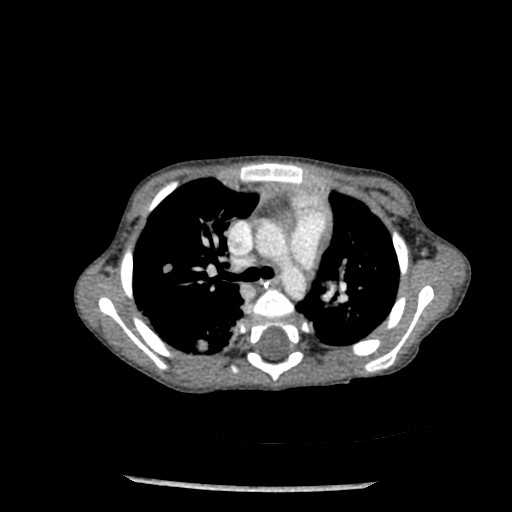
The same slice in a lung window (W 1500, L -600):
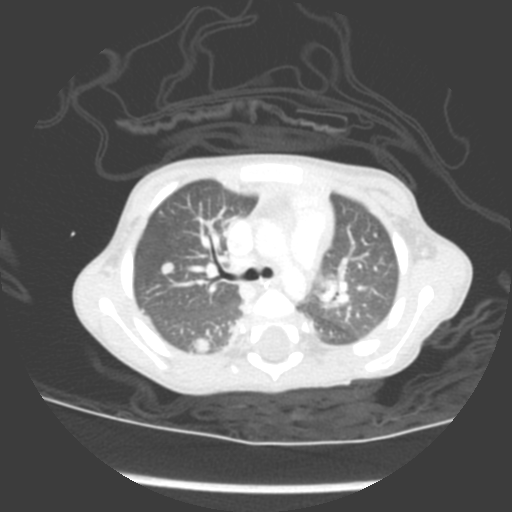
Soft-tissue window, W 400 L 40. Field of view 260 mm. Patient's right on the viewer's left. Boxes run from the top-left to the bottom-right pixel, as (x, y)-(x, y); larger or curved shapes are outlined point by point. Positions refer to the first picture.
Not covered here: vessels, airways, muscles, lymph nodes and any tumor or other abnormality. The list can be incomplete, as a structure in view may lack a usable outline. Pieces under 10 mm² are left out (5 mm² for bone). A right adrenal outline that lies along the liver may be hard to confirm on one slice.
Axial CT image, 3 y, male, with intravenous and oral contrast.
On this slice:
| Structure | Location |
|---|---|
| Spinal canal | outline (267, 328) (277, 328) (281, 330) (286, 336) (288, 342) (287, 351) (282, 357) (278, 359) (267, 359) (260, 352) (259, 340) (263, 332) |
| Right lung | outline (210, 176) (233, 190) (254, 192) (259, 200) (248, 217) (233, 218) (224, 232) (227, 255) (221, 259) (242, 280) (239, 292) (243, 299) (243, 315) (231, 329) (229, 342) (221, 351) (193, 354) (167, 344) (138, 310) (132, 291) (133, 251) (151, 211) (181, 184) with a hole (211, 263) (216, 268) (214, 276) (209, 276) (205, 270); about 39.8 cm² on this slice |
| Left lung | outline (332, 191) (363, 203) (381, 221) (391, 237) (399, 267) (397, 291) (388, 314) (364, 337) (348, 345) (329, 345) (320, 341) (313, 323) (296, 308) (310, 291) (322, 255) (332, 239) (334, 215) (328, 198) with a hole (344, 258) (347, 260) (344, 280) (348, 285) (348, 300) (326, 307) (319, 298) (325, 289) (321, 284) (338, 277) (338, 268); about 23.7 cm² on this slice |
| Esophagus | (258, 278)-(276, 289) |
| Skeleton | outline (103, 297) (107, 298) (112, 303) (116, 314) (125, 327) (163, 363) (165, 367) (160, 368) (134, 342) (124, 329) (110, 315) (104, 313) (100, 309) (99, 301); (121, 253)-(132, 295); outline (137, 319) (153, 332) (161, 342) (167, 352) (167, 355) (162, 355) (158, 353) (147, 343) (136, 327) (135, 321); outline (174, 183) (176, 185) (175, 187) (154, 207) (150, 209) (149, 208) (158, 193) (167, 186); outline (262, 164) (279, 164) (286, 166) (295, 166) (301, 170) (301, 181) (298, 183) (280, 180) (243, 179) (241, 177) (242, 168); outline (294, 352) (299, 352) (301, 354) (300, 360) (295, 365) (282, 371) (275, 379) (268, 372) (253, 365) (248, 359) (248, 355) (250, 353) (255, 353) (259, 356) (260, 360) (264, 364) (275, 366) (285, 363) (290, 355); (250, 326)-(265, 342); outline (270, 290) (274, 290) (286, 298) (292, 305) (292, 310) (284, 314) (272, 316) (256, 313) (253, 310) (257, 301); (283, 325)-(298, 342); (302, 325)-(307, 331); (355, 340)-(378, 355); outline (426, 286) (429, 286) (432, 289) (433, 297) (421, 311) (415, 324) (396, 352) (393, 361) (386, 367) (380, 367) (378, 369) (373, 369) (370, 371) (367, 370) (367, 364) (388, 354) (401, 341) (408, 331) (417, 311) (419, 293); (389, 299)-(404, 327); (393, 235)-(407, 272) |
| Outer skin contour | outline (244, 155) (299, 156) (383, 172) (405, 187) (429, 227) (463, 254) (469, 267) (469, 282) (463, 299) (455, 311) (428, 335) (407, 364) (384, 375) (333, 385) (274, 391) (190, 393) (168, 387) (132, 367) (87, 328) (76, 309) (76, 284) (83, 271) (112, 239) (128, 200) (139, 183) (150, 174) (179, 162) |